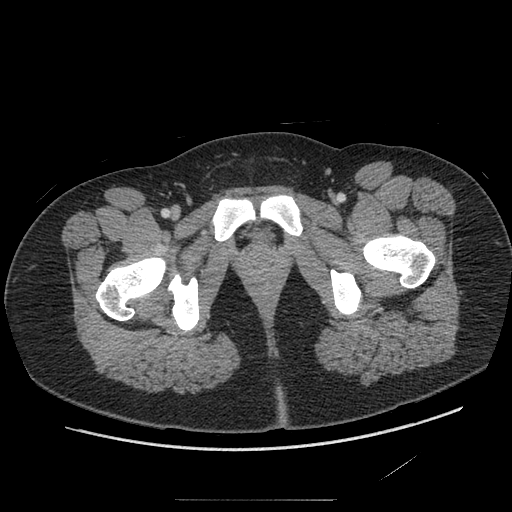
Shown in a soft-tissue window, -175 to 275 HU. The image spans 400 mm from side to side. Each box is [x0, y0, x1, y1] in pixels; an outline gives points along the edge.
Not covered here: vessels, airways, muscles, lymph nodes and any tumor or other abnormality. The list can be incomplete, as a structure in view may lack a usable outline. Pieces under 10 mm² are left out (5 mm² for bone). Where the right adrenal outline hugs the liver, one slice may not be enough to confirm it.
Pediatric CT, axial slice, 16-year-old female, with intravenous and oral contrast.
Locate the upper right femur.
Outline 154,257 165,262 165,269 159,284 143,295 130,297 126,300 125,306 134,310 130,318 118,320 109,316 101,308 96,297 96,292 107,275 116,268 126,267 141,260.
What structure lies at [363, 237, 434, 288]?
Upper left femur.
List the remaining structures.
Rectum: [254, 276, 272, 295]
Remaining bones: [168, 274, 199, 330]; [213, 198, 255, 241]; [260, 195, 302, 235]; [330, 270, 360, 314]
Body surface (skin): outline 253,132 292,132 336,147 367,143 416,148 456,165 481,186 497,210 511,241 509,296 497,338 484,367 443,391 370,419 324,429 276,429 253,435 207,435 137,425 84,409 40,387 30,375 18,349 4,302 4,288 14,255 44,208 61,194 93,178 127,168 159,164 211,140